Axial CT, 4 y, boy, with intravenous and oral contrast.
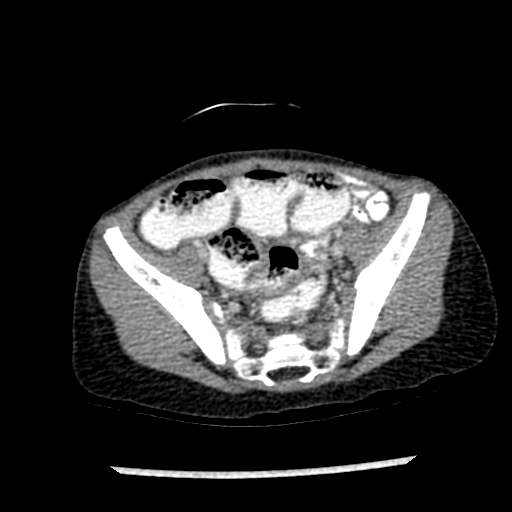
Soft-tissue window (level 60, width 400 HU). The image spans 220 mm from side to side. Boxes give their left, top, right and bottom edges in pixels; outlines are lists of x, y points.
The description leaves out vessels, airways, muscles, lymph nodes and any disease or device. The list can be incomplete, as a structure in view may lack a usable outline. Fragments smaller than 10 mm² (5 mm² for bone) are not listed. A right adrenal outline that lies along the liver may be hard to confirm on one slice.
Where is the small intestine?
Outline (335, 172) (351, 174) (369, 180) (387, 194) (389, 208) (385, 219) (380, 223) (369, 225) (357, 222) (346, 225) (342, 229) (342, 233) (334, 238) (328, 246) (333, 262) (332, 266) (329, 267) (321, 259) (303, 253) (298, 246) (302, 238) (330, 229) (349, 217) (354, 204) (354, 193) (350, 186).
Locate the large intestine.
Outline (248, 167) (328, 172) (340, 180) (351, 195) (350, 208) (344, 217) (319, 231) (303, 233) (295, 242) (302, 256) (323, 263) (327, 269) (323, 297) (311, 317) (303, 323) (261, 323) (258, 299) (253, 292) (224, 289) (210, 277) (208, 244) (204, 239) (183, 239) (173, 251) (162, 251) (151, 246) (138, 229) (138, 220) (148, 204) (169, 186).
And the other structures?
Skeleton: outline (116, 226) (128, 244) (145, 261) (200, 294) (203, 310) (221, 339) (224, 363) (218, 364) (211, 360) (183, 326) (119, 264) (104, 238) (106, 231); left=213, top=303, right=222, bottom=321; outline (338, 320) (343, 322) (343, 345) (335, 349) (339, 358) (331, 369) (316, 374) (308, 382) (300, 380) (311, 371) (308, 365) (284, 365) (268, 370) (265, 375) (273, 382) (272, 385) (267, 385) (260, 379) (244, 378) (238, 374) (234, 366) (236, 361) (228, 354) (226, 334) (229, 330) (240, 337) (239, 345) (243, 353) (242, 356) (245, 358) (251, 356) (262, 358) (272, 349) (269, 341) (284, 334) (295, 334) (301, 338) (299, 344) (307, 350) (316, 353) (323, 352) (331, 345) (331, 334) (338, 330); outline (424, 192) (428, 194) (429, 199) (420, 235) (395, 279) (369, 336) (359, 350) (350, 355) (347, 353) (348, 339) (357, 291) (354, 286) (357, 277) (395, 233) (409, 209) (414, 194)
Outer skin contour: outline (280, 148) (328, 154) (375, 168) (419, 176) (438, 186) (465, 218) (490, 274) (497, 307) (497, 328) (487, 354) (464, 371) (416, 387) (348, 404) (240, 420) (169, 413) (105, 399) (86, 390) (72, 366) (72, 308) (80, 257) (96, 222) (113, 206) (150, 182) (196, 160) (229, 151)